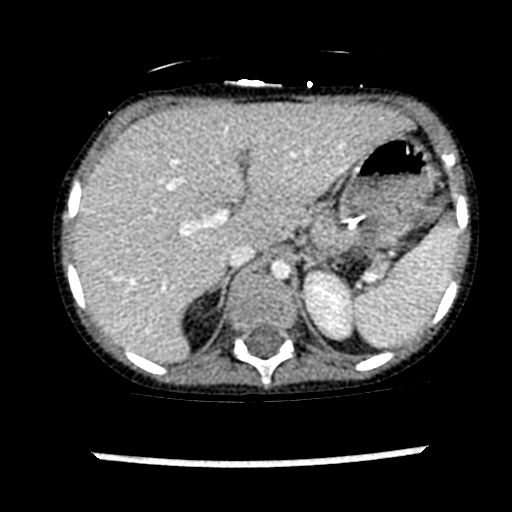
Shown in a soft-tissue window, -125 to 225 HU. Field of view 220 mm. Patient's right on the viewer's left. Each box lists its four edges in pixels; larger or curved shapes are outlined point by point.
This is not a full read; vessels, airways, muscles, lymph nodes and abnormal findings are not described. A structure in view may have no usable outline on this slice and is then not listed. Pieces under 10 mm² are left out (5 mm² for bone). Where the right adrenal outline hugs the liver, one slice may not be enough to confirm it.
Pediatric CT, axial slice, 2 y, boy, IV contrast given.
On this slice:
Liver: outline (271, 102) (306, 105) (375, 103) (403, 113) (416, 127) (396, 133) (371, 148) (319, 194) (290, 234) (257, 251) (242, 265) (227, 265) (220, 278) (194, 297) (180, 319) (181, 331) (189, 347) (186, 357) (156, 361) (122, 347) (88, 308) (76, 262) (75, 229) (91, 170) (128, 128) (154, 112) (179, 107)
Right adrenal gland: outline (232, 269) (235, 272) (229, 277) (227, 281) (222, 307) (219, 310) (208, 315) (202, 322) (201, 316) (214, 310) (217, 307) (221, 297) (222, 290) (218, 289) (211, 294) (207, 294) (207, 292) (215, 287)
Spinal canal: left=246, top=324, right=281, bottom=356
Left adrenal gland: left=302, top=252, right=316, bottom=271
Left kidney: outline (313, 270) (327, 272) (339, 277) (345, 282) (349, 290) (353, 312) (353, 328) (350, 335) (345, 339) (339, 341) (326, 335) (310, 316) (304, 298) (304, 279)
Pancreas: outline (329, 208) (332, 210) (333, 219) (339, 229) (343, 232) (350, 232) (355, 238) (352, 244) (344, 251) (339, 251) (332, 245) (327, 245) (319, 248) (312, 238) (311, 230) (314, 224) (321, 214)
Stomach: outline (400, 134) (418, 141) (437, 171) (435, 182) (414, 220) (404, 231) (385, 237) (366, 237) (342, 229) (338, 220) (339, 199) (352, 170) (373, 149)
Spleen: outline (447, 211) (455, 213) (458, 244) (448, 283) (435, 311) (401, 347) (386, 349) (370, 345) (357, 328) (354, 298) (378, 288) (394, 265) (423, 240)
Bones: left=68, top=183, right=81, bottom=216; left=68, top=266, right=84, bottom=307; left=127, top=352, right=164, bottom=374; outline (239, 339) (242, 341) (246, 347) (247, 352) (251, 356) (261, 360) (268, 360) (277, 355) (280, 351) (280, 348) (287, 340) (291, 342) (293, 349) (290, 352) (290, 357) (282, 360) (275, 366) (271, 373) (269, 382) (265, 383) (262, 380) (260, 371) (249, 362) (240, 359) (234, 351) (235, 343); left=357, top=353, right=391, bottom=370; left=434, top=282, right=456, bottom=322; left=444, top=156, right=453, bottom=162; left=456, top=196, right=467, bottom=228
Skin surface: outline (236, 79) (287, 85) (363, 85) (398, 90) (432, 106) (456, 135) (469, 162) (478, 200) (479, 243) (475, 272) (463, 307) (448, 332) (428, 354) (401, 373) (364, 387) (319, 393) (206, 396) (164, 392) (142, 387) (119, 375) (91, 350) (72, 324) (55, 277) (52, 224) (62, 180) (87, 138) (117, 104) (139, 92)